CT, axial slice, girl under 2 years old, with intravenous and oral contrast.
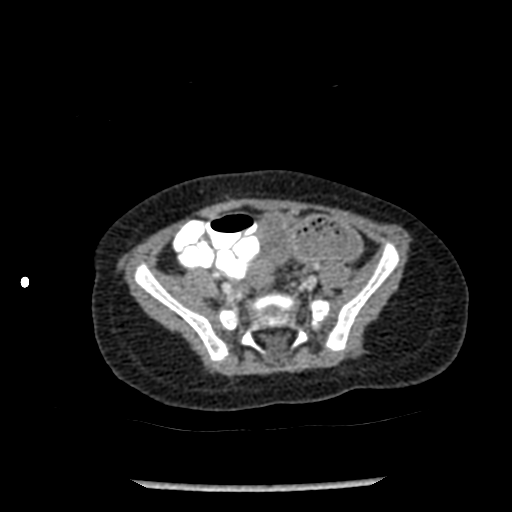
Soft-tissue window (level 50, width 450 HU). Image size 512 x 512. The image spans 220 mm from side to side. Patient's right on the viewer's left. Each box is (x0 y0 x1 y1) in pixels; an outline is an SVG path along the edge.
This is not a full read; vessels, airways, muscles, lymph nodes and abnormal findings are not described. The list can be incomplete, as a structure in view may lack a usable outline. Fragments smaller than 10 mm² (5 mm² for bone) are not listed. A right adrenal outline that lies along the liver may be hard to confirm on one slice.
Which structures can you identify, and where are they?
| Organ or tissue | Where |
|---|---|
| Small bowel | outline M269 210L299 216L287 236L291 257L279 267L272 285L257 277L248 283L249 293H238L216 269L185 267L178 261L172 239L187 221L233 211Z; area 13.1 cm² |
| Rectum | (250 280 265 289) |
| Large bowel | outline M314 212L337 217L347 222L359 234L363 242L360 255L346 262H327L321 259L309 263L297 262L293 257L290 244L291 230L302 217Z; area 5.6 cm² |
| Bone | outline M142 264L146 266L158 283L172 298L183 307L203 316L209 322L214 334L224 343L227 349V354L222 359L213 360L199 334L177 312L154 297L136 281V271Z; (219 310 236 329); (242 331 259 349); (254 295 292 309); (294 331 306 345); (311 300 329 325); outline M388 243L393 246L397 253V263L359 309L349 328L343 349L333 350L328 347L326 343L338 322V316L341 309L368 284Z |
| Body surface (skin) | outline M266 169L313 174L372 194L412 214L443 242L461 270L468 294L465 334L457 354L446 368L434 377L408 387L357 390L321 401L238 411H200L166 405L144 395L114 373L99 349L91 309L94 261L105 232L130 208L174 184L211 174Z |